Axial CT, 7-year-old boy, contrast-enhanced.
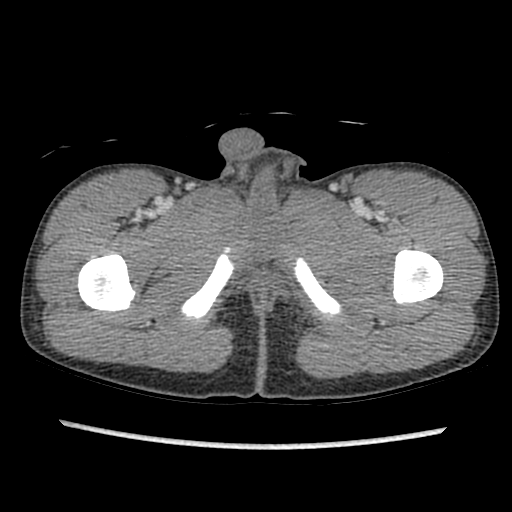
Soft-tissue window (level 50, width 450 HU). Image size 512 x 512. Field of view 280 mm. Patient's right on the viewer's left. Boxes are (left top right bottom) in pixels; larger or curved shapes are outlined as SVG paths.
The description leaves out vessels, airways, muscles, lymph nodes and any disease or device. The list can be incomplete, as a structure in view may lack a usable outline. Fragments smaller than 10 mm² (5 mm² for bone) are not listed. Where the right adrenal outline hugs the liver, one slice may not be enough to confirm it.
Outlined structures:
Right proximal femur: (79 256 133 309)
Gonads (testes): (236 162 249 179); (283 158 293 176)
Rectum: (252 277 271 307)
Left proximal femur: (394 251 442 302)
Other bones: outline M222 254H225L228 257L229 262L233 267L230 276L204 315L198 318L188 316L182 310L184 303L206 282L216 264L217 259Z; outline M298 258L303 259L320 286L339 304V310L336 313L331 314L329 312H324L320 310L304 290L303 286L296 277L294 269Z
Skin surface: outline M235 128L253 130L270 144L291 152L305 171L315 177L362 164L405 161L430 166L455 180L471 197L481 216L497 273L498 324L495 336L483 355L471 365L442 377L366 397L334 400L188 399L103 381L58 365L33 350L24 337L20 322L22 277L34 234L53 198L79 175L107 164L144 163L200 178L212 176L221 165V139Z